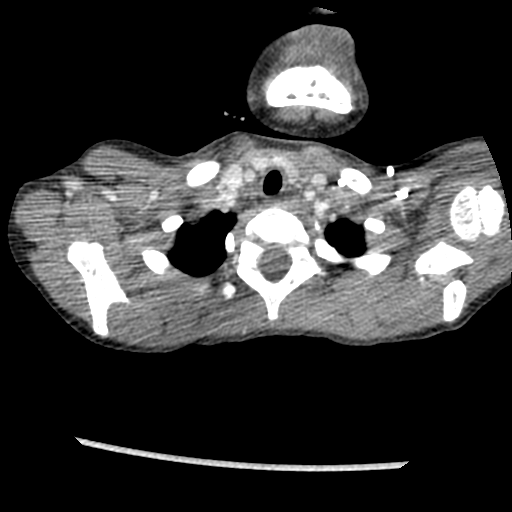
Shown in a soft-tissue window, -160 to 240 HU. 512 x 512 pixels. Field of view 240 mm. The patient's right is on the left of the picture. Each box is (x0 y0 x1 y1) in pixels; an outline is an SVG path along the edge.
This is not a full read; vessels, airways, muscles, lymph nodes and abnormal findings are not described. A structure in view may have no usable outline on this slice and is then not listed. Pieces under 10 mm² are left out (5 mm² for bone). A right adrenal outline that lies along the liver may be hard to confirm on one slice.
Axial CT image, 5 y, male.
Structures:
Spinal canal: outline M269 249L282 250L286 253L289 258V271L286 277L278 282H269L265 280L260 271V257L266 250Z. The right lung is at outline M213 209L237 213V221L225 237V260L215 272L209 275L202 277L186 275L170 263L166 250L175 232L186 219Z. The left lung is at outline M341 219H346L360 226L363 230L365 248L359 255L346 256L340 253L335 247L329 243L326 238V228L330 224Z. Esophagus: (263 195 286 208). The bones are at outline M77 241L89 244L97 243L102 247L104 259L128 300L126 302H112L108 306L106 310L107 333L104 335L96 332L93 327L85 283L80 272L67 256L69 247L73 242Z; outline M146 249L156 250L165 256L168 265L164 269L163 273L160 274L154 272L146 264L142 255V252Z; (162 215 182 232); outline M208 161H213L218 164V171L216 174L205 183L196 186L189 185L187 182V175L190 170L197 164Z; (224 285 234 296); (226 233 234 251); outline M271 208L289 212L301 223L308 236V242L303 245L321 272L313 274L288 293L279 303L277 317L274 319L268 317L263 297L237 272L241 243L244 240L262 248L256 258L254 269L268 282L277 283L289 271L292 256L288 249L300 245V241L294 240L285 244L277 241L267 242L255 233L247 235L245 231L250 220Z; outline M313 66L326 69L347 90L351 105L349 111L338 113L316 106H273L268 103L266 98L268 86L280 73L290 68Z; (314 222 319 229); (315 239 341 261); outline M345 168H351L361 172L370 182L371 187L369 190L361 194L346 185L341 177V171Z; outline M370 252L375 254H384L389 256L390 258L386 266L380 272L373 275H371L367 270L358 267L355 263V260L357 258L367 255Z; (364 217 384 233); outline M441 241L449 246L461 250L469 256L472 261L470 263H465L452 268L444 274L419 273L415 267L416 261L422 254L427 252Z; outline M455 280H459L465 286V297L458 315L451 320H446L443 317V291L449 283Z; outline M487 185L499 195L503 203V213L498 230L491 235L480 231L473 239H463L455 232L451 223L450 210L452 204L456 196L467 186L473 188L477 195Z. Skin surface at outline M312 19L333 24L348 34L366 85L365 112L344 139L345 146L352 153L371 162L395 163L461 139L477 140L486 148L510 208V285L455 329L426 338L386 344L354 346L318 338L279 336L141 353L105 347L78 333L50 306L12 254L7 225L20 189L107 140H126L163 152L183 153L248 127L251 116L246 90L254 63L275 38Z.